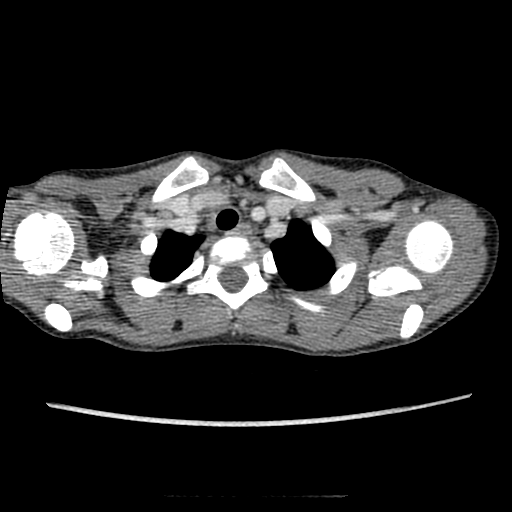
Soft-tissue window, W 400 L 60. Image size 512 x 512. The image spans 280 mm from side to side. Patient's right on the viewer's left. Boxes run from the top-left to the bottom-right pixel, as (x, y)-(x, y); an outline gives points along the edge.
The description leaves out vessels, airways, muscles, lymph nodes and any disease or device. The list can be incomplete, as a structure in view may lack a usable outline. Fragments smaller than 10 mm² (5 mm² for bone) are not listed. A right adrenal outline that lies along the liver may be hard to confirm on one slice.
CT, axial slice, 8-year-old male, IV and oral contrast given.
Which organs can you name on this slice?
Right lung, spinal canal, esophagus and left lung.
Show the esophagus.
At (220, 228)-(244, 238).
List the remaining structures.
Right lung: outline (168, 231) (176, 232) (185, 236) (200, 236) (202, 239) (193, 251) (189, 264) (172, 279) (160, 281) (152, 276) (150, 266) (156, 254) (159, 242)
Spinal canal: outline (228, 266) (241, 268) (247, 276) (247, 282) (236, 293) (226, 291) (218, 280) (217, 275) (219, 270) (223, 267)
Left lung: outline (296, 220) (302, 222) (309, 229) (333, 263) (331, 276) (324, 283) (308, 289) (297, 289) (284, 279) (278, 271) (272, 250) (272, 243) (283, 238) (288, 232) (290, 224)
Skeleton: outline (36, 212) (40, 213) (44, 219) (47, 213) (58, 214) (70, 225) (74, 242) (73, 249) (70, 257) (58, 272) (39, 275) (28, 273) (23, 268) (22, 264) (24, 262) (14, 255) (16, 250) (14, 240) (19, 224) (30, 214); outline (52, 303) (59, 304) (67, 310) (71, 318) (71, 326) (68, 329) (60, 330) (53, 326) (46, 318) (45, 310); outline (99, 257) (102, 257) (107, 264) (107, 272) (104, 277) (98, 275) (93, 276) (101, 284) (100, 291) (84, 289) (76, 290) (66, 285) (68, 281) (86, 281) (87, 280) (85, 279) (88, 278) (89, 275) (82, 271) (81, 265) (83, 261) (86, 261) (88, 263) (93, 262); outline (138, 277) (149, 278) (164, 285) (154, 295) (144, 297) (135, 291) (132, 284) (133, 280); (140, 232)-(157, 254); outline (189, 157) (192, 157) (196, 163) (207, 172) (207, 181) (205, 183) (184, 190) (162, 201) (155, 201) (153, 196) (162, 180) (186, 158); outline (201, 256) (203, 258) (203, 266) (201, 271) (197, 275) (179, 282) (173, 282) (182, 272); outline (254, 262) (259, 267) (259, 274) (265, 282) (266, 288) (263, 291) (249, 297) (236, 308) (230, 307) (223, 300) (212, 293) (188, 292) (188, 285) (200, 280) (204, 276) (209, 265) (213, 264) (219, 268) (219, 271) (216, 273) (216, 277) (224, 290) (228, 293) (237, 293) (243, 288) (249, 279) (247, 272) (243, 267); outline (229, 236) (240, 237) (245, 239) (249, 245) (249, 250) (246, 250) (244, 252) (244, 256) (239, 259) (219, 263) (220, 257) (218, 255) (211, 255) (213, 247) (215, 243) (219, 240); outline (276, 158) (283, 160) (309, 186) (314, 195) (313, 199) (303, 201) (295, 200) (296, 199) (294, 197) (274, 189) (264, 187) (260, 184) (259, 181) (262, 173) (272, 166); (263, 251)-(276, 272); (299, 300)-(316, 310); (312, 220)-(331, 245); outline (349, 263) (353, 263) (355, 266) (351, 279) (340, 292) (332, 293) (331, 279) (333, 275) (342, 265); outline (388, 265) (392, 267) (402, 267) (419, 281) (421, 287) (419, 289) (409, 289) (401, 291) (392, 294) (391, 296) (374, 295) (368, 289) (370, 279) (369, 275) (373, 271); outline (412, 304) (417, 304) (421, 308) (423, 313) (422, 318) (415, 331) (411, 335) (403, 337) (400, 334) (403, 317) (406, 310); outline (425, 221) (433, 221) (442, 226) (452, 241) (450, 256) (443, 266) (434, 272) (423, 271) (416, 267) (408, 257) (406, 250) (406, 240) (409, 233) (413, 228)
Outer skin contour: outline (276, 149) (375, 160) (478, 204) (493, 217) (498, 230) (497, 260) (487, 285) (468, 307) (426, 336) (402, 346) (344, 357) (312, 356) (253, 345) (211, 345) (158, 352) (128, 350) (91, 339) (51, 335) (1, 296) (1, 210) (18, 186) (59, 170) (122, 166) (182, 151) (242, 158)